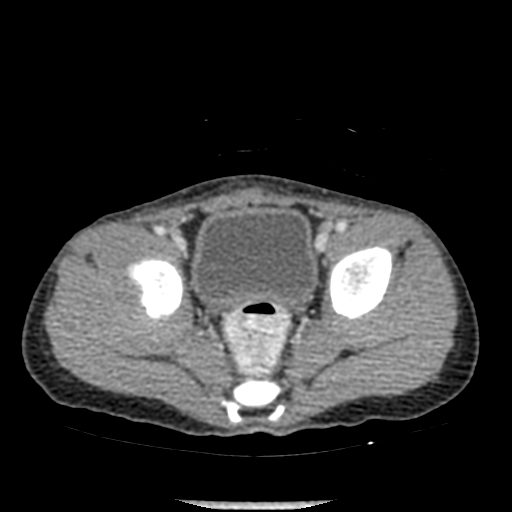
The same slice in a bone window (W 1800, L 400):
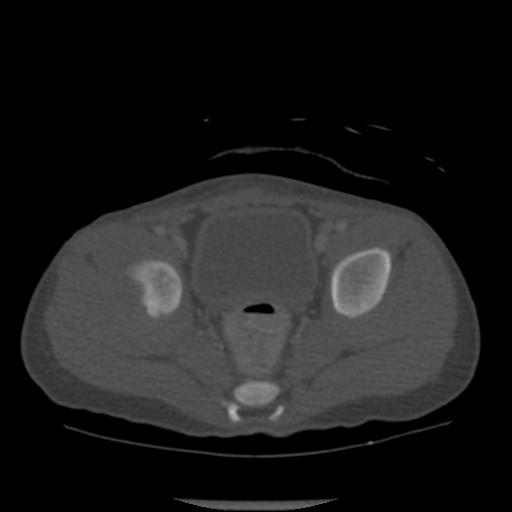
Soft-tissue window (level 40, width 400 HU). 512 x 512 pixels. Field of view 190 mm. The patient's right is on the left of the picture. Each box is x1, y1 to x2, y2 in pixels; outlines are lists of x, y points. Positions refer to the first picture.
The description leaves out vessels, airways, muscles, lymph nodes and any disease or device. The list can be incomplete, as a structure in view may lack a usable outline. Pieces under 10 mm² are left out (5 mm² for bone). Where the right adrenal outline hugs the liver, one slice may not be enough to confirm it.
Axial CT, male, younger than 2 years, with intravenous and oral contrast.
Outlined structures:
- Urinary bladder: outline [244, 208, 292, 209, 300, 211, 306, 218, 315, 271, 313, 292, 306, 302, 293, 303, 261, 296, 203, 300, 194, 290, 192, 261, 202, 224, 217, 212]
- Rectum: outline [252, 299, 268, 300, 285, 308, 290, 314, 289, 330, 275, 370, 269, 378, 254, 378, 237, 372, 221, 328, 221, 319, 227, 310]
- Bones: outline [149, 261, 164, 261, 168, 263, 175, 269, 181, 283, 181, 298, 178, 306, 170, 313, 161, 313, 156, 317, 152, 317, 146, 312, 146, 308, 142, 302, 142, 287, 135, 279, 133, 273, 138, 265]; x1=225 y1=402 x2=240 y2=421; outline [249, 381, 267, 381, 277, 386, 279, 391, 269, 402, 264, 404, 247, 405, 241, 403, 234, 396, 234, 390, 240, 385]; outline [374, 247, 382, 248, 390, 254, 391, 270, 382, 298, 374, 307, 356, 317, 350, 318, 338, 313, 332, 305, 330, 295, 333, 269, 345, 257]
- Skin surface: outline [242, 173, 300, 180, 385, 202, 415, 214, 429, 225, 459, 268, 477, 318, 479, 345, 475, 367, 468, 382, 453, 398, 425, 415, 408, 420, 380, 421, 283, 436, 204, 437, 70, 407, 56, 401, 40, 387, 23, 355, 23, 326, 32, 295, 64, 244, 88, 224, 117, 210, 204, 180]